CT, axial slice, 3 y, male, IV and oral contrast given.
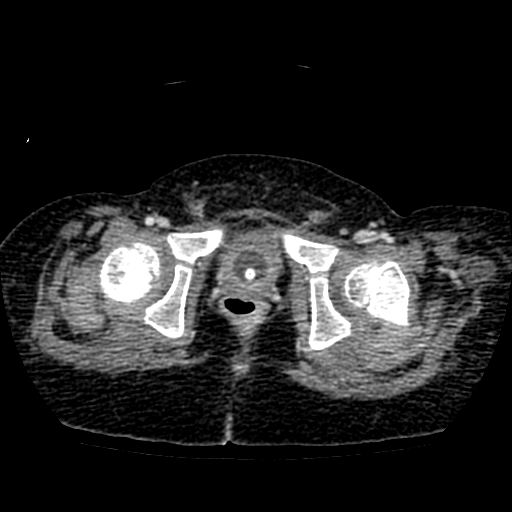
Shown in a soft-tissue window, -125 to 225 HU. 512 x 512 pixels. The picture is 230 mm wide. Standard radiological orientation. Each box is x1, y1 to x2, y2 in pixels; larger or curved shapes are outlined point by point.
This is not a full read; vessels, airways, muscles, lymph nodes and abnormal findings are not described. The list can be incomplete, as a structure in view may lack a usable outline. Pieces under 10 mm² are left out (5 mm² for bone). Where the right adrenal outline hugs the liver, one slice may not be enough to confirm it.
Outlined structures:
Head of the right femur: outline [131, 242, 147, 244, 157, 252, 159, 274, 153, 287, 142, 297, 131, 301, 115, 301, 109, 298, 102, 289, 101, 270, 106, 258, 115, 248]; area 5.8 cm²
Rectum: x1=218 y1=294 x2=261 y2=325; area 2.2 cm²
Bladder: outline [241, 239, 268, 240, 274, 244, 279, 253, 279, 275, 276, 281, 265, 291, 255, 292, 234, 287, 227, 284, 222, 278, 221, 266, 224, 255, 232, 243]; area 5.4 cm²
Head of the left femur: outline [386, 261, 397, 263, 409, 285, 407, 304, 409, 326, 373, 317, 366, 309, 351, 303, 346, 297, 344, 281, 354, 267, 367, 262, 375, 262, 379, 266]; area 6.4 cm²
Remaining bones: outline [177, 265, 190, 269, 191, 274, 183, 307, 183, 332, 177, 337, 170, 337, 147, 323, 144, 318, 146, 315, 146, 309, 161, 300, 168, 292, 174, 280, 175, 267]; x1=167 y1=230 x2=221 y2=263; x1=284 y1=235 x2=337 y2=272; x1=309 y1=277 x2=350 y2=349
Body surface (skin): outline [237, 153, 270, 154, 313, 162, 366, 187, 399, 210, 473, 205, 492, 208, 510, 217, 510, 302, 481, 375, 457, 412, 439, 430, 411, 439, 343, 447, 185, 447, 89, 433, 67, 424, 48, 404, 26, 367, 1, 303, 1, 236, 36, 209, 59, 198, 86, 192, 133, 192, 187, 163]